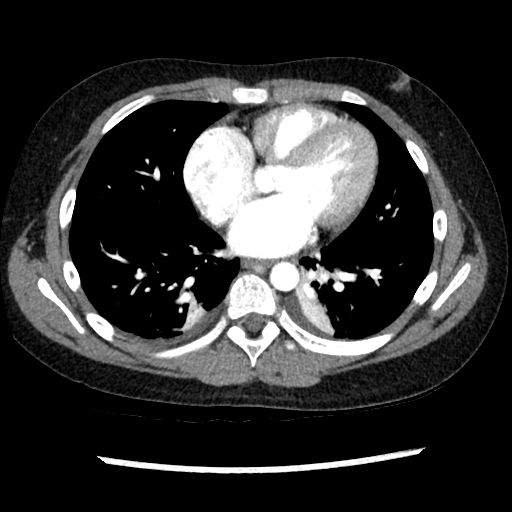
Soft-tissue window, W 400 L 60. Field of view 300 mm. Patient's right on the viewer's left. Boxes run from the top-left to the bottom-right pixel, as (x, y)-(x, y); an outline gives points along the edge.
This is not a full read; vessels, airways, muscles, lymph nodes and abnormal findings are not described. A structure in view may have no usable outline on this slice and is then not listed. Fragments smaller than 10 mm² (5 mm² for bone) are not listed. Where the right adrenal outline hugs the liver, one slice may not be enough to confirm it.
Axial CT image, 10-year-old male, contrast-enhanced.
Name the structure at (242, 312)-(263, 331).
Vertebral canal.
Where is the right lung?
Outline (166, 100) (209, 102) (224, 104) (227, 108) (194, 139) (185, 155) (181, 177) (197, 218) (223, 241) (221, 247) (210, 251) (202, 251) (190, 243) (191, 252) (195, 256) (213, 256) (226, 262) (237, 259) (238, 269) (222, 299) (210, 308) (206, 308) (194, 293) (194, 275) (188, 275) (180, 284) (176, 281) (170, 283) (166, 290) (176, 294) (172, 303) (177, 312) (184, 315) (183, 321) (169, 327) (167, 336) (157, 328) (154, 336) (144, 337) (114, 324) (88, 298) (70, 252) (70, 230) (78, 185) (100, 141) (133, 112) with a hole (156, 164) (160, 168) (158, 182) (135, 171) (140, 169) (150, 173) with a hole (100, 243) (107, 251) (117, 251) (130, 263) (122, 264) (107, 257) (100, 250) with a hole (136, 267) (141, 267) (149, 275) (131, 296) (129, 292) (135, 284) (131, 274); area 85.7 cm².
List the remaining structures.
- Heart: outline (290, 102) (334, 106) (370, 131) (378, 158) (373, 186) (354, 219) (335, 238) (314, 251) (283, 258) (236, 254) (203, 221) (190, 199) (183, 175) (187, 155) (198, 136) (224, 115) (250, 105); area 82.1 cm²
- Esophagus: (240, 258)-(275, 269)
- Left lung: outline (345, 103) (370, 110) (393, 131) (421, 174) (431, 203) (433, 249) (425, 275) (392, 321) (362, 337) (350, 336) (345, 326) (337, 327) (334, 321) (340, 324) (340, 317) (333, 312) (331, 316) (320, 296) (325, 286) (341, 294) (348, 283) (363, 282) (369, 278) (378, 288) (384, 278) (381, 267) (357, 263) (348, 270) (342, 268) (339, 260) (337, 264) (329, 265) (322, 257) (323, 249) (343, 234) (366, 206) (380, 169) (376, 136) (343, 107); area 45.1 cm²
- Bone: outline (40, 278) (43, 278) (47, 282) (55, 295) (70, 311) (83, 329) (82, 333) (77, 330) (63, 310) (41, 292) (38, 287) (38, 280); (59, 189)-(75, 227); (63, 262)-(79, 290); outline (89, 313) (96, 314) (103, 318) (112, 327) (113, 333) (110, 340) (101, 336) (90, 325) (87, 319) (87, 315); outline (145, 96) (149, 96) (150, 99) (127, 114) (109, 129) (104, 132) (102, 131) (105, 124) (116, 112) (131, 102) (143, 98); outline (222, 319) (225, 321) (225, 323) (219, 333) (210, 342) (203, 346) (170, 357) (157, 355) (169, 350) (185, 346) (205, 336) (213, 330); outline (268, 322) (273, 322) (278, 328) (279, 332) (256, 357) (255, 363) (252, 365) (249, 355) (242, 347) (228, 336) (227, 332) (232, 326) (237, 326) (243, 331) (244, 336) (247, 339) (254, 341) (261, 339) (263, 337) (262, 331); (228, 274)-(275, 318); (233, 88)-(266, 103); outline (282, 311) (285, 311) (289, 318) (303, 330) (319, 338) (327, 340) (347, 342) (360, 341) (387, 334) (390, 334) (390, 337) (379, 347) (363, 354) (335, 355) (320, 353) (305, 348) (286, 330) (280, 322); (342, 91)-(365, 103); outline (408, 141) (413, 142) (421, 150) (427, 163) (428, 168) (426, 172) (423, 171) (417, 165) (412, 157) (407, 147); outline (434, 271) (437, 275) (437, 278) (432, 292) (428, 298) (422, 303) (417, 302) (414, 299) (416, 291) (425, 278); outline (466, 264) (469, 265) (469, 271) (464, 280) (449, 294) (439, 307) (433, 309) (432, 307) (437, 299) (450, 284) (456, 274); (433, 210)-(447, 240)
- Body surface (skin): outline (329, 56) (384, 62) (424, 84) (458, 118) (489, 172) (510, 240) (510, 278) (488, 333) (457, 372) (433, 391) (373, 409) (299, 412) (254, 407) (196, 407) (131, 399) (98, 391) (55, 372) (19, 343) (1, 297) (1, 213) (30, 136) (60, 96) (96, 72) (133, 60) (182, 58) (222, 64) (271, 64)